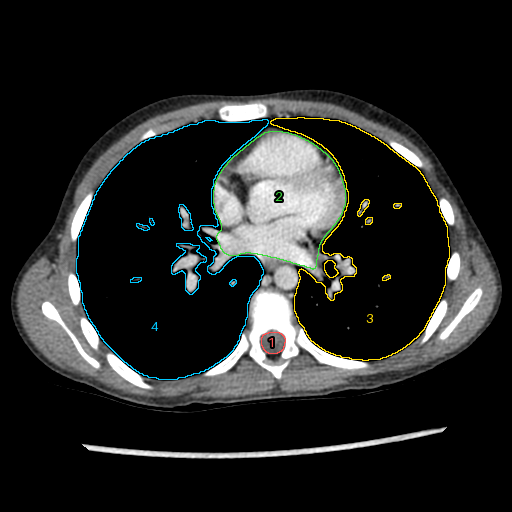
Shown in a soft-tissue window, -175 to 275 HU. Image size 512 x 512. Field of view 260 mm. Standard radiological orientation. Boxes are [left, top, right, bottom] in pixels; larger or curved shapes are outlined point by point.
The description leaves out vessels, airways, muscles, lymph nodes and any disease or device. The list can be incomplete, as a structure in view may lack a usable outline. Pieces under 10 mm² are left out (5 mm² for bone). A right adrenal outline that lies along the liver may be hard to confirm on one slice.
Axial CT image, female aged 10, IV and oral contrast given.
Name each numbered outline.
1: spinal canal
2: heart
3: left lung
4: right lung
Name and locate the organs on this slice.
- Right lung: outline 262,119 268,120 267,125 230,156 213,180 211,205 218,225 201,225 197,232 216,253 207,267 210,273 218,272 236,256 254,256 263,269 259,285 249,298 239,340 226,357 199,373 177,379 143,375 103,341 82,303 76,273 78,236 94,195 119,161 149,138 204,120 248,122 with a hole 180,204 190,214 191,230 181,226 with a hole 177,243 198,245 196,251 206,258 195,268 200,278 198,287 191,294 185,289 185,273 182,270 174,274 171,272 172,264 185,252; about 82.5 cm² on this slice
- Heart: outline 268,131 288,132 313,143 333,160 341,175 345,205 321,241 313,269 256,253 228,255 216,239 221,224 213,203 215,181 234,155; about 35.2 cm² on this slice
- Spinal canal: [261, 332, 285, 353]
- Esophagus: [264, 259, 279, 271]
- Left lung: outline 297,117 339,120 386,144 423,175 447,226 449,258 439,301 419,335 386,357 351,359 325,351 310,340 294,311 299,269 321,282 331,300 342,289 340,279 356,272 350,257 322,251 322,244 342,219 348,202 346,183 338,163 312,139 270,123 275,118; [324, 260, 338, 277]; about 62.6 cm² on this slice
- Skeleton: outline 44,302 49,302 56,309 63,323 78,341 82,349 98,363 99,365 97,367 94,367 81,355 67,331 59,323 53,319 50,319 43,313 42,305; [68, 275, 79, 303]; [71, 196, 90, 238]; [81, 319, 97, 347]; outline 110,354 118,358 126,366 136,373 142,382 148,386 140,387 122,377 110,365 108,361 108,356; outline 243,336 247,340 247,349 228,369 220,373 210,375 208,372 225,360 236,349; [220, 104, 265, 120]; outline 261,294 283,297 289,308 289,322 297,333 302,330 307,339 317,348 338,358 361,362 363,366 348,369 323,363 297,342 294,343 297,347 297,353 285,358 282,356 286,345 285,336 275,329 269,329 259,337 259,346 265,356 263,361 266,364 279,366 286,363 281,375 276,377 250,354 252,345 249,335 254,326 254,303; [391, 142, 421, 165]; [424, 302, 446, 340]; [440, 200, 453, 223]; outline 478,288 481,290 481,295 477,303 457,323 444,339 441,338 441,333 459,313 466,300; [448, 254, 459, 278]
- Outer skin contour: outline 305,89 339,92 377,106 406,123 432,150 484,238 499,273 499,305 479,337 461,353 429,371 376,389 347,391 315,399 242,405 201,404 171,409 148,409 120,401 68,379 40,361 26,345 14,323 12,290 22,266 50,229 68,184 92,145 123,118 165,98 189,94 255,95